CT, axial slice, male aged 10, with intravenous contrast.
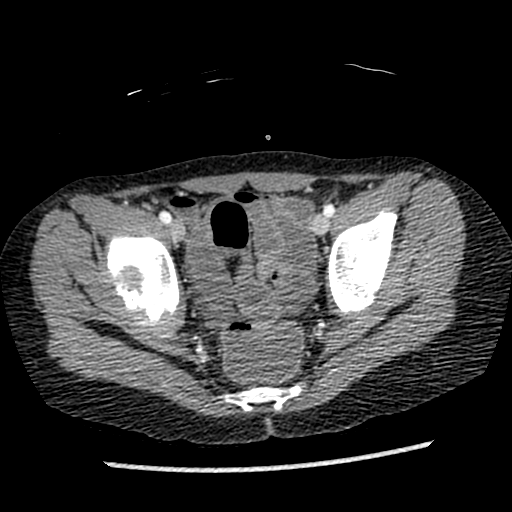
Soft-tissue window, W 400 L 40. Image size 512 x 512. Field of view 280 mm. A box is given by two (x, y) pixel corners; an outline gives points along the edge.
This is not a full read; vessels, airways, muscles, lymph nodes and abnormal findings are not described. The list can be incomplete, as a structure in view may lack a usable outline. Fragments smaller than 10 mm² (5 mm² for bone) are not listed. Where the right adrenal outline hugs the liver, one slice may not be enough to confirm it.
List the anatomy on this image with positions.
- Small bowel: outline (172, 190) (183, 190) (200, 200) (205, 241) (212, 250) (224, 257) (230, 272) (236, 313) (222, 320) (214, 328) (210, 328) (200, 319) (186, 283) (183, 259) (188, 227) (159, 200) (163, 193); outline (239, 190) (301, 197) (314, 204) (310, 228) (317, 243) (319, 280) (315, 297) (300, 314) (285, 315) (256, 272) (250, 212) (232, 195)
- Large bowel: outline (220, 197) (241, 203) (248, 213) (254, 273) (275, 301) (279, 310) (275, 317) (248, 315) (239, 308) (235, 291) (235, 274) (240, 259) (235, 254) (214, 249) (207, 240) (206, 210) (215, 199)
- Rectum: outline (236, 318) (298, 321) (303, 328) (304, 345) (297, 373) (288, 380) (276, 383) (237, 384) (225, 379) (222, 373) (220, 331) (224, 321)
- Bone: outline (146, 236) (160, 242) (168, 252) (175, 269) (179, 293) (179, 300) (175, 306) (167, 312) (164, 311) (156, 321) (148, 319) (143, 309) (132, 310) (126, 306) (119, 291) (132, 279) (127, 273) (111, 270) (108, 265) (108, 253) (114, 241) (121, 237); outline (294, 386) (300, 387) (301, 390) (299, 393) (295, 396) (291, 396) (286, 399) (278, 409) (274, 407) (277, 402) (275, 399) (257, 402) (249, 401) (247, 404) (251, 407) (251, 409) (245, 410) (240, 405) (235, 402) (230, 402) (226, 398) (229, 394) (238, 394) (252, 389) (289, 389); outline (382, 211) (396, 216) (384, 275) (370, 304) (359, 310) (344, 312) (335, 302) (330, 290) (328, 263) (332, 247) (342, 232) (371, 221)
- Body surface (skin): outline (262, 150) (287, 150) (334, 158) (418, 158) (461, 179) (485, 200) (510, 232) (511, 272) (510, 298) (495, 344) (480, 374) (463, 387) (417, 409) (379, 417) (342, 433) (270, 439) (241, 447) (159, 442) (73, 417) (49, 404) (26, 368) (1, 298) (1, 244) (18, 222) (55, 191) (81, 178) (127, 174) (205, 156)